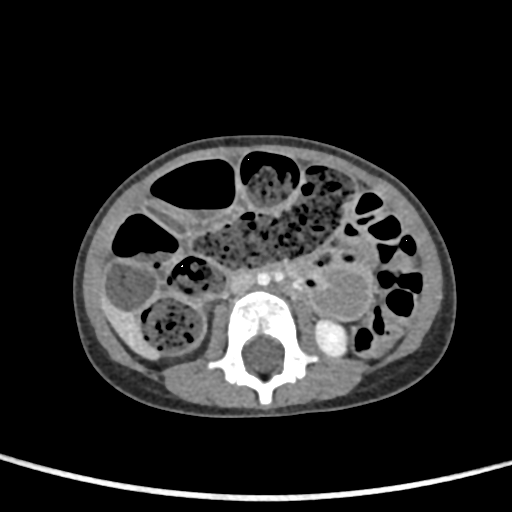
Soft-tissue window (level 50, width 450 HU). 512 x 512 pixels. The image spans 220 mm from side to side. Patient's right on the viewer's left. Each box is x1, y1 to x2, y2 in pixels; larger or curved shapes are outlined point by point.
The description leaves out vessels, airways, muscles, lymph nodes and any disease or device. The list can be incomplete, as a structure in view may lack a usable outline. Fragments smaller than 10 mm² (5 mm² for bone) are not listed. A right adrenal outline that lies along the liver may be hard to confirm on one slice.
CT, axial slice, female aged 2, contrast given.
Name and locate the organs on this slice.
The liver is at outline [104, 299, 115, 310, 125, 312, 133, 318, 140, 337, 158, 352, 159, 356, 156, 359, 148, 359, 140, 355, 121, 337, 102, 309, 101, 303]. The large intestine is at outline [257, 149, 279, 152, 301, 162, 326, 164, 351, 175, 358, 182, 353, 203, 336, 232, 313, 254, 273, 267, 239, 271, 232, 275, 219, 298, 204, 309, 206, 329, 199, 346, 182, 355, 164, 357, 144, 339, 136, 318, 112, 305, 104, 294, 102, 279, 112, 239, 140, 195, 160, 175, 195, 160]; outline [385, 268, 402, 272, 418, 271, 424, 276, 424, 286, 414, 318, 402, 339, 385, 355, 366, 358, 356, 353, 354, 335, 367, 318, 372, 306, 374, 280]; x1=399 y1=234 x2=416 y2=257. Small intestine at outline [364, 190, 378, 194, 396, 213, 403, 226, 397, 240, 397, 249, 404, 256, 415, 259, 416, 266, 407, 270, 386, 266, 375, 270, 364, 263, 356, 252, 341, 247, 332, 254, 329, 263, 316, 272, 305, 276, 296, 273, 291, 265, 315, 255, 328, 244, 345, 223, 356, 199]. Duodenum at outline [343, 249, 355, 254, 359, 261, 370, 269, 372, 275, 373, 289, 369, 307, 362, 318, 352, 322, 336, 321, 315, 313, 310, 305, 305, 285, 307, 277, 326, 268, 334, 255]. Left kidney: x1=315 y1=320 x2=348 y2=357. The skeleton is at outline [257, 291, 276, 296, 286, 304, 295, 327, 298, 347, 305, 355, 317, 358, 305, 364, 305, 374, 301, 378, 297, 377, 294, 382, 276, 386, 271, 391, 271, 400, 267, 404, 260, 401, 259, 393, 254, 388, 231, 383, 225, 378, 221, 367, 209, 367, 211, 362, 217, 362, 226, 355, 228, 326, 235, 303] with a hole [260, 331, 278, 340, 285, 351, 282, 372, 268, 382, 259, 381, 249, 374, 241, 358, 243, 345]. Outer skin contour: outline [225, 136, 293, 137, 335, 146, 383, 169, 417, 198, 445, 244, 456, 291, 451, 337, 440, 359, 422, 378, 394, 395, 348, 409, 283, 417, 228, 418, 187, 415, 147, 405, 116, 389, 96, 370, 82, 345, 73, 302, 74, 267, 91, 222, 110, 195, 147, 164, 181, 146].